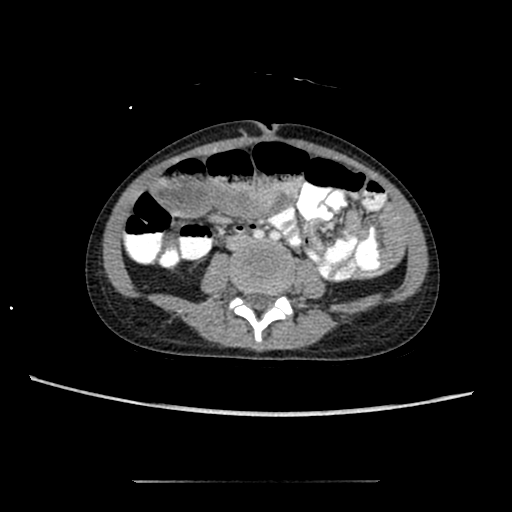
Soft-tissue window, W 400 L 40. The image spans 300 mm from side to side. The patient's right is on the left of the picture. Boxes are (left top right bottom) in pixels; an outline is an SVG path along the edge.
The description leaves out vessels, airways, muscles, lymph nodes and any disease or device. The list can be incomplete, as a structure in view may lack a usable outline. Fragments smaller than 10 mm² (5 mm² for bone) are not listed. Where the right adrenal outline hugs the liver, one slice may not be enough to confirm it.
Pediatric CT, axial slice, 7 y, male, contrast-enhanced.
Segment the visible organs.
The small intestine is at (208 213 232 225); outline M314 156L355 167L385 189L405 238V253L393 268L369 279L328 281L314 262L304 253L291 249L282 233L269 222L268 218L293 207L302 245L320 257L324 255L342 227L351 204L341 211L334 226L324 233L319 218L308 220L301 214L296 202L304 171Z; 35.7 cm². The large intestine is at outline M270 139L289 142L311 154L295 200L290 201L286 208L269 216L266 212L243 217L211 209L200 219L213 233L214 242L208 254L200 259L182 260L165 267L139 263L129 257L122 242L124 222L137 197L161 173L185 158L245 148L254 142Z; (233 223 257 232); outline M297 213H299L306 223L315 220L317 221V230L319 237L325 246V249L321 254L316 253L310 247L304 244L302 240L301 229Z; 50.1 cm². Bones: outline M281 297H284L289 303L291 313L285 314V317L282 319L280 318L271 321L261 331V339L259 341L256 340L254 328L249 321L243 316L237 314L234 311V309L230 307L231 302L236 298H239L242 301L240 304L249 308L252 311L255 319L259 322L263 319L265 314L275 306L276 301Z. Skin surface at outline M237 120L302 124L333 134L374 158L412 195L433 236L439 285L429 318L408 342L381 355L354 360L249 361L151 351L126 341L104 323L92 304L85 278L88 241L102 208L118 186L159 150L202 128Z.